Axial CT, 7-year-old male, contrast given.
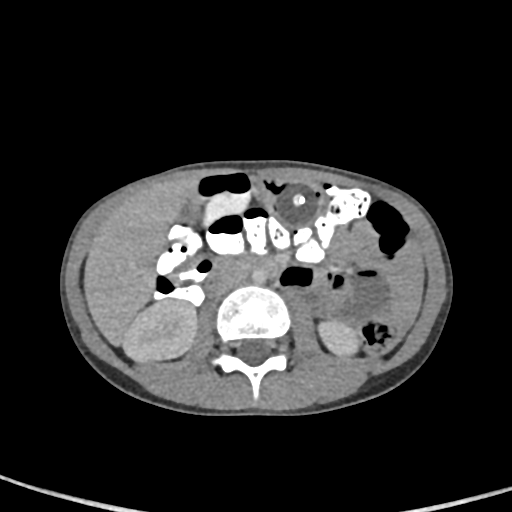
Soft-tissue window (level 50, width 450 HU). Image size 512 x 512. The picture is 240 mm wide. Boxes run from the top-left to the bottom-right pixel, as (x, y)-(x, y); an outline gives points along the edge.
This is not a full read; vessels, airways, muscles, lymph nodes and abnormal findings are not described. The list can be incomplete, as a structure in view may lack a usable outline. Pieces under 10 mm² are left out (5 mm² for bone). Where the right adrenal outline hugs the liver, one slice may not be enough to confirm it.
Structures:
Liver: outline (190, 178) (196, 180) (195, 186) (177, 205) (155, 256) (151, 294) (129, 322) (119, 344) (114, 345) (97, 326) (86, 301) (85, 270) (94, 238) (109, 216) (135, 194) (157, 184)
Gallbladder: (176, 197)-(193, 221)
Stomach: outline (263, 177) (301, 179) (317, 184) (321, 188) (324, 198) (321, 211) (307, 225) (299, 227) (284, 225) (267, 208) (259, 195) (257, 184) (258, 180)
Duodenum: outline (246, 257) (262, 257) (270, 259) (276, 264) (277, 272) (274, 275) (271, 275) (263, 269) (255, 269) (245, 273) (232, 273) (222, 280) (219, 292) (214, 297) (209, 297) (204, 290) (204, 284) (214, 268) (220, 262) (225, 260)
Small intestine: (195, 171)-(252, 226); outline (379, 198) (393, 204) (406, 218) (422, 255) (420, 305) (413, 323) (405, 332) (399, 323) (381, 319) (368, 319) (351, 326) (338, 319) (316, 318) (303, 302) (276, 282) (283, 264) (321, 264) (336, 231) (350, 228)
Large intestine: outline (323, 183) (362, 188) (368, 192) (370, 201) (361, 217) (333, 232) (320, 261) (301, 262) (286, 252) (221, 255) (201, 283) (205, 296) (200, 305) (176, 297) (153, 298) (157, 257) (174, 224) (184, 222) (204, 228) (220, 216) (238, 214) (258, 206) (287, 228) (304, 228) (315, 222) (324, 209); (357, 321)-(403, 355)
Right kidney: outline (165, 299) (183, 300) (195, 309) (197, 321) (192, 343) (176, 357) (151, 361) (131, 358) (123, 348) (126, 331) (142, 311)
Left kidney: (318, 320)-(358, 355)
Skeleton: outline (222, 355) (236, 357) (251, 367) (259, 366) (271, 357) (282, 355) (285, 358) (286, 366) (282, 370) (270, 369) (262, 376) (259, 383) (258, 394) (255, 398) (250, 379) (242, 371) (234, 369) (229, 372) (226, 372) (219, 363) (214, 362); outline (248, 286) (257, 286) (275, 293) (283, 301) (287, 310) (289, 326) (282, 335) (277, 337) (243, 337) (224, 341) (217, 327) (218, 311) (230, 294) (239, 288)
Outer skin contour: outline (258, 160) (303, 161) (362, 174) (406, 193) (428, 212) (445, 244) (452, 275) (449, 311) (433, 349) (414, 373) (389, 391) (360, 403) (319, 413) (200, 415) (163, 408) (125, 393) (90, 365) (66, 323) (60, 296) (60, 272) (75, 225) (85, 211) (102, 197) (152, 174) (191, 164)